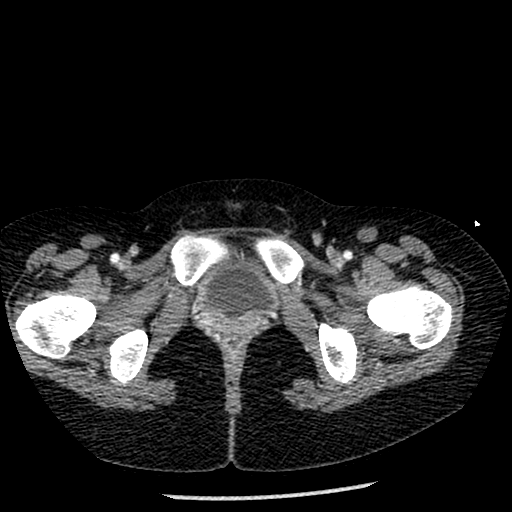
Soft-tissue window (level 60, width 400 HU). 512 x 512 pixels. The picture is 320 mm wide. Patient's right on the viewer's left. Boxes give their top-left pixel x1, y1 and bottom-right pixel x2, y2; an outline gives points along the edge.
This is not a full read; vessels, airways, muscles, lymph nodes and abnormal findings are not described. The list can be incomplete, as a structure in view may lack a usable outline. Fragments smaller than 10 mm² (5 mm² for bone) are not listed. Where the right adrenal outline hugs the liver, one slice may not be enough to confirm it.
Pediatric CT, axial slice, 12-year-old girl, IV and oral contrast given.
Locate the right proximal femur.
Outline [58, 295, 77, 296, 89, 300, 95, 307, 96, 315, 90, 326, 69, 345, 69, 353, 54, 358, 30, 349, 19, 336, 15, 321, 30, 303].
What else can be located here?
Urinary bladder: outline [224, 257, 241, 258, 258, 266, 268, 277, 277, 294, 277, 307, 264, 314, 244, 315, 219, 311, 201, 304, 197, 300, 200, 280, 212, 265]
Left proximal femur: outline [411, 286, 437, 295, 447, 303, 451, 311, 450, 322, 444, 336, 437, 343, 424, 348, 416, 347, 409, 339, 410, 334, 407, 331, 381, 327, 370, 318, 367, 312, 368, 303, 375, 296, 398, 292]
Other bones: x1=109 y1=329 x2=148 y2=383; x1=171 y1=236 x2=226 y2=285; x1=257 y1=240 x2=303 y2=283; x1=318 y1=323 x2=357 y2=382
Skin surface: outline [229, 178, 276, 180, 344, 206, 397, 206, 422, 210, 457, 225, 484, 249, 507, 280, 510, 296, 487, 363, 456, 411, 431, 427, 370, 455, 300, 471, 255, 472, 224, 467, 200, 473, 171, 473, 132, 469, 102, 459, 68, 429, 38, 389, 16, 345, 1, 297, 1, 229, 28, 214, 57, 207, 97, 206, 135, 210, 180, 186]